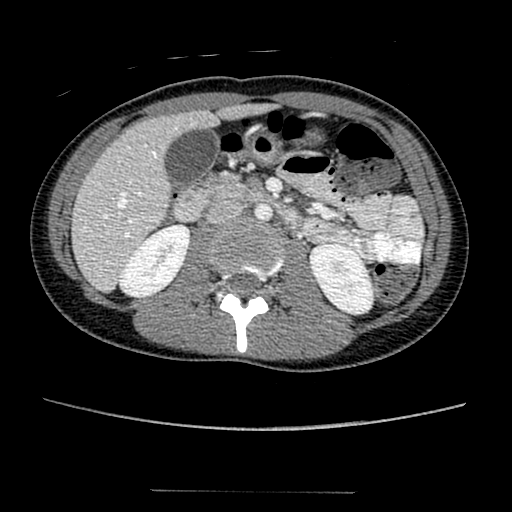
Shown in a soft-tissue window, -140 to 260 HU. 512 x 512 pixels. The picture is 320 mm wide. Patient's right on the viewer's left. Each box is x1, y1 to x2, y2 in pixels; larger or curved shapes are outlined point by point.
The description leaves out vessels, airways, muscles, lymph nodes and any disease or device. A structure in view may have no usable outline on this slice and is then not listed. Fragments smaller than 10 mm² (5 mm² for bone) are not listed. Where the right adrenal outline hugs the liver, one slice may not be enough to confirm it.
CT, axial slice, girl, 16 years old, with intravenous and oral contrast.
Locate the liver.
Outline [250, 103, 279, 106, 233, 120, 220, 118, 214, 126, 183, 129, 165, 145, 161, 170, 170, 193, 163, 218, 127, 259, 115, 288, 108, 293, 96, 289, 84, 277, 76, 261, 71, 219, 78, 190, 106, 149, 127, 129, 152, 118, 187, 111, 215, 113, 228, 106].
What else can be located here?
Spinal canal: outline [239, 271, 249, 272, 259, 279, 259, 288, 252, 294, 241, 295, 235, 293, 228, 287, 228, 278, 233, 273]
Gallbladder: outline [195, 128, 207, 128, 215, 134, 217, 154, 211, 168, 202, 177, 188, 184, 178, 184, 171, 181, 164, 172, 164, 153, 175, 137, 182, 132]
Stomach: outline [263, 130, 273, 133, 282, 142, 281, 157, 277, 161, 269, 165, 261, 165, 256, 163, 252, 159, 249, 152, 249, 145, 252, 136, 255, 133]; outline [311, 128, 319, 128, 325, 135, 323, 142, 316, 147, 304, 143, 304, 134, 307, 130]
Pancreas: outline [214, 178, 228, 179, 239, 182, 247, 188, 247, 193, 243, 197, 218, 198, 216, 197, 216, 187, 213, 182]
Duodenum: outline [201, 181, 208, 182, 212, 185, 214, 193, 211, 201, 202, 215, 195, 221, 185, 223, 178, 220, 173, 212, 173, 205, 175, 200, 188, 187]; outline [230, 131, 235, 131, 243, 137, 243, 153, 232, 155, 224, 155, 222, 153, 220, 148, 220, 138, 225, 133]; outline [252, 189, 257, 189, 261, 191, 277, 202, 287, 204, 296, 208, 301, 215, 301, 227, 297, 230, 287, 228, 283, 224, 275, 210, 270, 205, 264, 202, 252, 201, 248, 197, 249, 192]
Small intestine: outline [316, 152, 325, 153, 335, 161, 333, 183, 346, 198, 363, 198, 387, 190, 395, 196, 410, 195, 416, 200, 424, 224, 418, 263, 390, 260, 367, 263, 346, 243, 313, 242, 304, 235, 303, 223, 309, 216, 328, 221, 336, 219, 357, 233, 363, 230, 347, 213, 299, 191, 277, 175, 276, 169, 287, 158]
Large intestine: outline [174, 184, 181, 187, 181, 190, 175, 196, 171, 203, 171, 211, 174, 220, 161, 226, 166, 219, 172, 194, 172, 185]; x1=240 y1=117 x2=252 y2=127; outline [271, 110, 290, 112, 302, 117, 306, 121, 307, 126, 302, 133, 301, 139, 289, 142, 284, 140, 279, 133, 269, 129, 265, 125, 264, 119, 266, 113]; outline [348, 122, 360, 122, 370, 126, 391, 147, 400, 165, 400, 177, 396, 183, 358, 196, 346, 195, 338, 188, 335, 176, 339, 163, 334, 150, 334, 137, 339, 127]; outline [384, 262, 416, 266, 419, 269, 417, 278, 405, 297, 396, 305, 387, 308, 380, 307, 376, 303, 372, 277, 372, 267, 378, 263]
Right kidney: outline [178, 224, 188, 228, 189, 240, 185, 257, 174, 278, 165, 287, 151, 295, 144, 297, 126, 295, 121, 290, 119, 281, 133, 253, 152, 234]
Left kidney: outline [326, 243, 351, 248, 363, 262, 371, 281, 373, 295, 372, 305, 366, 313, 353, 315, 340, 310, 325, 296, 318, 285, 311, 268, 310, 254, 314, 247]
Bones: outline [229, 293, 239, 299, 240, 305, 243, 308, 247, 306, 248, 302, 251, 299, 256, 298, 258, 296, 265, 301, 268, 307, 265, 312, 261, 314, 256, 314, 247, 324, 245, 328, 247, 345, 243, 352, 239, 351, 236, 345, 237, 343, 235, 322, 232, 315, 220, 308, 220, 304, 223, 297]; x1=244 y1=266 x2=261 y2=275; x1=268 y1=260 x2=282 y2=274
Skin surface: outline [276, 74, 323, 78, 372, 94, 402, 112, 431, 143, 455, 185, 469, 237, 463, 281, 443, 317, 421, 338, 389, 357, 366, 365, 318, 373, 279, 371, 235, 361, 180, 361, 145, 355, 101, 341, 70, 322, 44, 291, 30, 247, 34, 202, 48, 170, 60, 153, 82, 130, 109, 110, 161, 86, 204, 76, 251, 78]